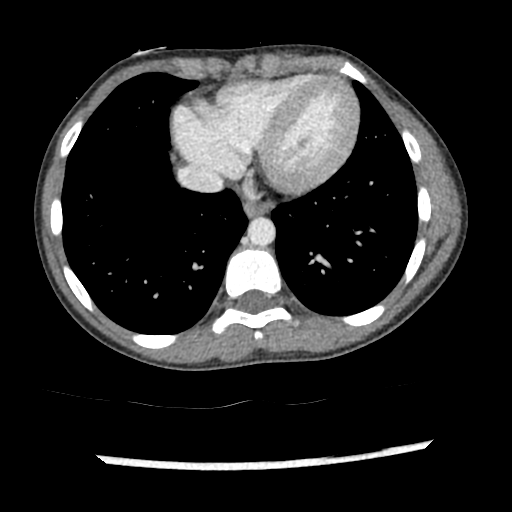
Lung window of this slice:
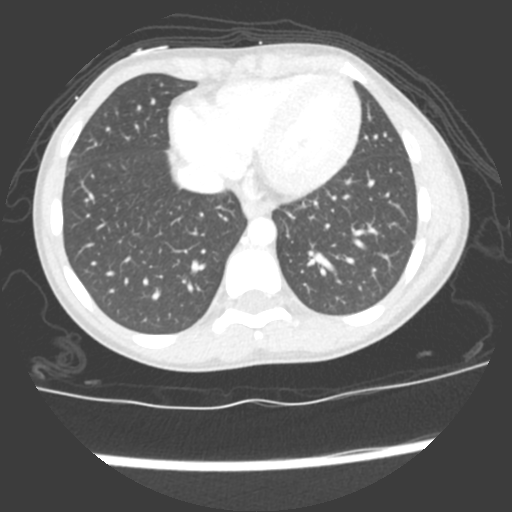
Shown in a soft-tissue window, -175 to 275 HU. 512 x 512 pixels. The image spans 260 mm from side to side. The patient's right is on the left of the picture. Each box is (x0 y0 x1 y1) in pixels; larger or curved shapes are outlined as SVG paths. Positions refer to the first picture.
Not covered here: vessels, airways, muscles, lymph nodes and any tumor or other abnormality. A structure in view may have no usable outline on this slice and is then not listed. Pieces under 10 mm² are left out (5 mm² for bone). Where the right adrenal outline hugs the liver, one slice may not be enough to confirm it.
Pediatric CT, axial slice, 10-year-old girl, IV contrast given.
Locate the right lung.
Outline M153 72L196 83L192 89L175 97L169 106V147L166 152L173 181L180 188L200 194L230 190L247 219L239 240L227 257L221 282L207 310L192 325L176 333H141L111 319L96 304L70 265L62 233L66 163L82 129L121 84Z with a hole M194 260L202 263L204 268L193 272L191 263Z.
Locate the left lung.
Outline M355 83H359L377 101L403 143L415 182L417 228L403 272L383 298L354 313L329 315L305 305L286 282L276 256L277 231L272 212L281 204L297 200L325 184L352 155L362 120Z with a hole M310 250L321 253L334 268L327 269L323 276L319 272V264L309 266L307 253Z.
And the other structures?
Vertebral canal: (243 291 265 312)
Heart: outline M309 72L343 75L351 84L359 105V122L351 150L326 180L304 193L274 204L243 196L229 187L216 192L193 190L177 180L172 166L169 124L171 107L178 98L225 80Z
Esophagus: (244 200 269 217)
Bone: (50 200 62 234); (61 122 81 155); outline M65 267L73 273L83 286L89 297L91 309L87 308L72 291L64 275Z; (133 335 175 348); outline M277 307L283 308L289 314L290 318L288 320H272L261 327H249L242 323H231L227 325L220 333H216L212 328L217 319L222 316L226 310L230 308L250 314H257L262 311Z; (226 250 280 297); (256 332 261 337); (340 62 365 82); outline M376 306H382L383 311L377 318L368 324L354 326L347 323L344 320V318L363 312Z; (403 131 420 161); outline M421 240H423L425 244L424 253L415 273L408 281H406V268L408 262L414 248L417 243Z; (418 188 431 220)
Body surface (skin): outline M277 44L328 46L353 55L404 96L434 128L453 158L466 196V234L454 266L428 300L392 331L355 350L326 359L182 370L145 363L112 349L86 331L66 310L46 275L40 257L34 224L36 186L42 161L56 130L102 74L138 52L156 48L234 49Z